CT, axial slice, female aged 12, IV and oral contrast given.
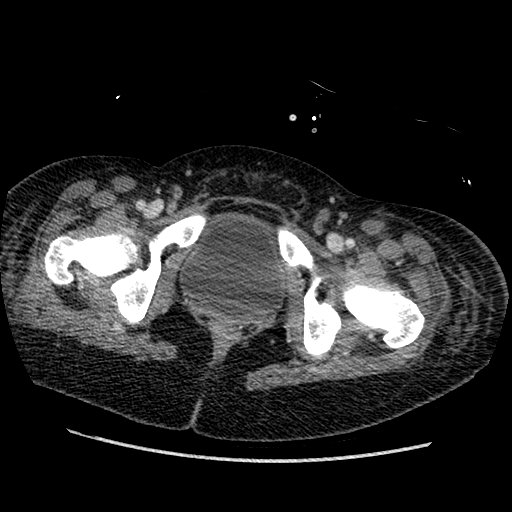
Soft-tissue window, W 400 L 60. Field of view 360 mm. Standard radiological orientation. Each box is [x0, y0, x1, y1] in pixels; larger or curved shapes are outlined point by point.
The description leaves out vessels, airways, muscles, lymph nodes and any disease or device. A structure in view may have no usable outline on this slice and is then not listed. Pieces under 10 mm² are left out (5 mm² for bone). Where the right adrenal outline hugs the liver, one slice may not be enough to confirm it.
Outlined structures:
- Urinary bladder: outline 225,216 250,218 269,229 285,281 283,298 275,309 253,316 231,317 209,311 185,294 181,272 186,260 210,222; 40.8 cm²
- Rectum: [211, 323, 241, 347]; 2.7 cm²
- Right proximal femur: outline 107,235 120,236 131,247 131,262 122,270 110,275 97,275 76,260 70,259 67,269 73,277 69,282 57,283 49,277 45,266 45,257 55,240 60,237 85,240; 14.8 cm²
- Left proximal femur: outline 357,286 382,293 395,292 411,300 418,307 423,317 423,325 417,336 404,345 393,347 383,340 384,333 360,322 346,306 347,293; 15.1 cm²
- Other bones: outline 194,215 199,215 205,220 197,238 185,247 181,247 175,242 163,247 159,255 160,274 147,310 139,321 130,322 118,309 116,297 111,290 112,284 132,274 137,269 146,270 151,260 150,242 168,226; [131, 244, 136, 252]; [278, 230, 312, 268]; outline 316,277 320,278 314,289 314,297 316,301 319,304 329,304 339,316 341,323 329,349 318,356 309,353 303,343 303,300
- Skin surface: outline 221,145 254,146 297,158 326,173 355,194 432,210 452,218 474,233 494,256 509,289 499,332 484,366 456,390 376,427 330,439 273,444 230,443 206,439 188,431 143,427 38,384 20,354 1,295 1,217 12,188 36,170 67,158 124,156 160,164 194,150